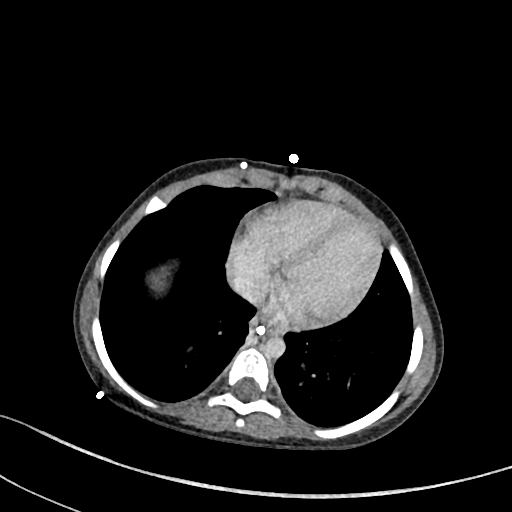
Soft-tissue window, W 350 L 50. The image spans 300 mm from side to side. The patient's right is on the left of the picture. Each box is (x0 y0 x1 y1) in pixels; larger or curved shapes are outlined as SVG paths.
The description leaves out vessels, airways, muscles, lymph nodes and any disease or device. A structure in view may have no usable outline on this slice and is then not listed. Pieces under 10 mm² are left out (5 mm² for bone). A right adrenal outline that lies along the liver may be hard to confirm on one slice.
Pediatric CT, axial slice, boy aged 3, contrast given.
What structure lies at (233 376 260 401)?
Vertebral canal.
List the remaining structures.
Right lung: outline M198 186L254 188L270 192L273 197L248 209L239 218L221 262L223 283L254 308L247 321L243 342L200 391L177 401H164L135 387L112 362L104 342L100 304L108 267L128 235L147 216L163 210L177 196Z with a hole M171 249L183 250L189 255L195 275L178 289L171 300L158 308H145L131 295V283L141 266Z with a hole M191 341L196 344L198 355L190 354L185 371L182 360Z; area 72.7 cm²
Liver: (143 258 180 300); area 3.7 cm²
Heart: outline M290 197L318 200L345 208L366 220L382 243L378 269L361 301L342 319L316 329H286L234 291L226 278L228 252L243 216L263 204Z; area 54.6 cm²
Esophagus: (249 314 275 344); area 1.8 cm²
Left lung: outline M385 253L391 257L409 297L411 347L405 368L389 394L364 415L338 425L311 423L286 400L274 372L276 363L286 351L285 336L289 332L299 334L321 330L346 320L370 291Z with a hole M303 359L307 371L302 389L296 384L301 376L299 363Z with a hole M346 368L359 372L352 377L350 393L345 389Z with a hole M313 371L320 381L319 395L315 392V381L309 377Z; area 43.8 cm²
Bone: outline M96 321L99 324L105 351L115 372L130 389L138 396L149 402L151 405L145 404L129 393L113 378L104 366L98 354L92 332L94 322Z; (101 243 117 272); (146 198 163 212); outline M225 394H229L245 404L258 400H264L276 408L279 411V414L277 416H274L265 411L239 413L228 405L220 403L210 404V401L212 399Z; (230 348 267 389); (237 420 242 425); outline M393 394L396 395V398L390 408L383 415L365 427L338 437H323L318 434V432L320 431L334 430L364 417L380 406Z; outline M392 248H395L398 251L407 266L411 277L410 289L407 287L392 256Z; (408 329 422 371)
Body surface (skin): outline M225 157L344 175L375 194L405 229L439 313L443 357L437 379L421 404L380 439L359 447L331 450L277 449L207 439L164 427L116 406L92 381L78 350L73 321L78 283L92 253L120 215L160 176L189 162Z